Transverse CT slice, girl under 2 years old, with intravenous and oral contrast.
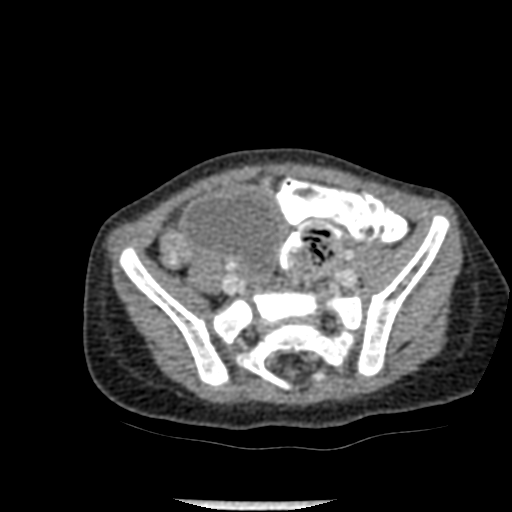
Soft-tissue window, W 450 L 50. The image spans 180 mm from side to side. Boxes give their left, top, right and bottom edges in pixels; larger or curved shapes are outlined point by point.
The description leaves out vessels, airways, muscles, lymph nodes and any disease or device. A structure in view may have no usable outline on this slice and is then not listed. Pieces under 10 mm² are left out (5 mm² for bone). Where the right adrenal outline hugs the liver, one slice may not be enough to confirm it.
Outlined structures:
| Organ or tissue | Where |
|---|---|
| Large intestine | outline (171, 230) (176, 231) (180, 235) (189, 247) (191, 253) (190, 261) (176, 269) (170, 269) (167, 267) (160, 257) (161, 240) (163, 236); outline (281, 177) (373, 196) (401, 216) (408, 229) (392, 243) (358, 243) (320, 277) (294, 275) (280, 264) (291, 225) (270, 186) |
| Urinary bladder | outline (215, 192) (257, 200) (280, 215) (286, 225) (286, 234) (272, 265) (256, 270) (238, 269) (200, 251) (184, 239) (180, 221) (188, 204) |
| Skeleton | outline (127, 248) (131, 248) (135, 252) (146, 271) (163, 290) (203, 321) (209, 342) (226, 370) (228, 377) (226, 381) (212, 385) (201, 379) (195, 359) (181, 330) (169, 315) (136, 285) (121, 265) (121, 255); outline (237, 300) (243, 300) (249, 306) (252, 317) (250, 322) (238, 332) (231, 343) (228, 343) (215, 330) (213, 325) (214, 317) (224, 311); outline (283, 325) (311, 326) (320, 335) (332, 340) (339, 337) (343, 332) (347, 332) (352, 336) (353, 340) (339, 365) (328, 362) (315, 351) (309, 349) (297, 350) (292, 345) (287, 349) (279, 348) (272, 351) (263, 360) (263, 365) (272, 375) (287, 384) (288, 387) (284, 388) (244, 367) (237, 361) (239, 355) (249, 354) (259, 343) (264, 341) (267, 335); outline (272, 293) (297, 293) (310, 295) (313, 296) (316, 306) (311, 313) (299, 316) (289, 315) (270, 322) (261, 316) (253, 298) (257, 294); left=328, top=296, right=362, bottom=329; outline (435, 216) (443, 216) (448, 221) (440, 246) (431, 263) (405, 296) (395, 314) (387, 337) (382, 366) (376, 373) (364, 375) (358, 367) (367, 312) (372, 297) (383, 291) (408, 264) (427, 236) |
| Outer skin contour | outline (274, 147) (323, 152) (431, 188) (449, 197) (464, 212) (510, 281) (507, 299) (510, 307) (479, 377) (467, 392) (440, 405) (334, 427) (226, 430) (145, 417) (122, 408) (100, 390) (85, 358) (82, 311) (88, 259) (102, 226) (127, 204) (200, 162) (231, 152) |